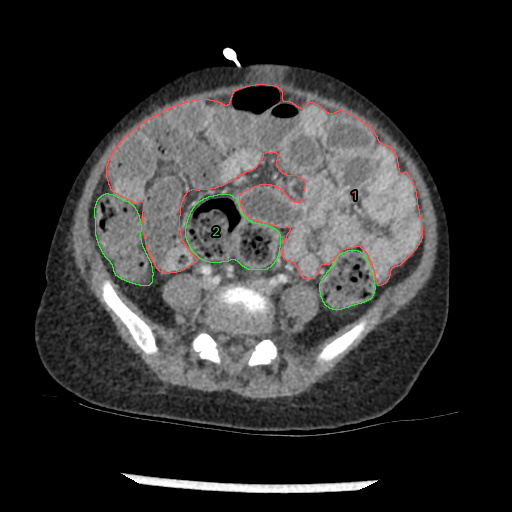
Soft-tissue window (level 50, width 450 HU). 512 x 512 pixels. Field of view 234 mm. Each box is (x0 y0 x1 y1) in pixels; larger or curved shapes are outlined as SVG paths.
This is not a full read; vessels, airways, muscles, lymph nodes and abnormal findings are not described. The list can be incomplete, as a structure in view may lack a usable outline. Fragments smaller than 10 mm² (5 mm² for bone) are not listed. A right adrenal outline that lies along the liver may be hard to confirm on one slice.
Transverse CT slice, 3-year-old female, IV contrast given.
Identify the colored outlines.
1: small intestine
2: large intestine
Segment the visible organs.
[{"structure": "small intestine", "location": ["outline M255 84L277 86L284 101L301 108L313 102L329 113L345 111L368 125L378 140L394 151L399 171L407 172L415 187L422 238L413 252L391 269L385 283L377 285L370 260L359 246L342 249L329 264L320 266L315 277L303 278L295 264L282 256L290 228L256 221L243 212L239 195L259 184L277 186L293 201L302 200L304 181L296 175L282 173L277 167L278 155L275 152L264 153L255 168L221 186L188 191L181 203L179 227L182 240L197 261L176 272L165 273L156 268L145 244L143 203H134L118 195L108 184L106 165L112 152L133 129L167 108L196 99H209L226 105L234 90Z"]},
{"structure": "large intestine", "location": ["outline M105 193L130 202L137 210L141 224V242L151 262L153 272L152 282L149 285L135 284L115 275L112 265L98 245L95 235L94 207L97 199Z", "outline M217 194L232 195L246 218L268 225L279 232V253L270 267L248 269L234 259L209 262L192 251L185 237L190 211L198 201Z", "outline M347 250H358L366 257L373 274L374 293L370 299L364 302L341 309H332L322 301L319 283L337 256Z"]},
{"structure": "bones", "location": ["outline M106 282L109 283L120 300L150 329L154 339V344L156 348L155 351L147 353L136 342L128 327L107 304L103 296V287Z", "(193 333 219 362)", "(223 287 265 311)", "(248 340 276 365)", "outline M362 322L363 329L345 349L331 359L326 360L320 357V354L328 344Z"]},
{"structure": "skin surface", "location": ["outline M258 63L300 66L341 80L380 108L422 158L443 205L449 240L448 309L435 350L408 393L392 409L367 421L329 429L248 432L126 415L76 396L48 372L35 341V319L44 288L50 244L76 177L112 127L165 84L211 65L246 70Z"]}]